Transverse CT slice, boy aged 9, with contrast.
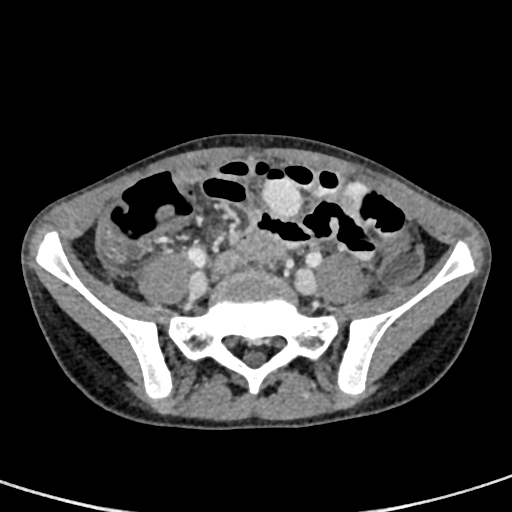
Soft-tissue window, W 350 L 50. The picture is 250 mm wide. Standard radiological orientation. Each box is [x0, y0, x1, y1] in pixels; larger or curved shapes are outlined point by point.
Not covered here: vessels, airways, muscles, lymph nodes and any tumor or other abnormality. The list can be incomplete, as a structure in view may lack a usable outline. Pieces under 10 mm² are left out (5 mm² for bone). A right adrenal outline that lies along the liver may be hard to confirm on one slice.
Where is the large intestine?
Outline 163,170 172,173 178,186 193,201 193,215 176,233 164,233 153,238 121,274 113,276 103,267 96,250 95,238 100,215 125,187 143,176; [380, 231, 424, 287].
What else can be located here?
Small intestine: outline 237,159 307,165 353,178 386,195 413,222 401,234 387,240 369,261 358,258 336,241 315,240 299,246 278,264 249,265 225,277 213,278 209,271 210,260 239,242 249,219 239,207 226,201 193,198 179,184 173,170 with a hole 256,177 264,180 258,196 252,195 247,187
Bones: outline 50,232 57,234 74,274 94,297 118,314 131,319 152,322 155,325 158,345 171,381 170,390 165,396 154,398 146,391 138,357 124,333 78,290 38,263 36,258 40,245; outline 272,300 283,300 308,318 331,316 337,331 316,358 297,354 268,372 255,393 250,391 244,375 210,355 189,358 170,336 170,322 175,317 200,317 223,302 265,303 with a hole 228,334 251,339 278,334 287,340 287,345 266,364 251,369 221,343 221,338; outline 458,242 466,245 473,262 473,270 443,283 400,314 384,330 372,352 363,390 356,394 342,390 338,383 338,374 348,346 350,324 354,320 394,310 417,295 440,272
Skin surface: outline 231,133 295,136 343,148 389,168 462,209 478,222 490,247 490,267 483,295 459,355 427,391 381,413 327,424 210,430 154,426 122,418 93,403 66,377 38,325 24,282 22,244 33,219 63,196 158,152 197,138